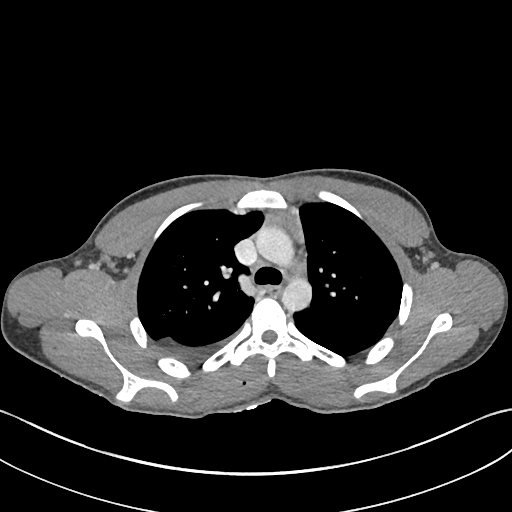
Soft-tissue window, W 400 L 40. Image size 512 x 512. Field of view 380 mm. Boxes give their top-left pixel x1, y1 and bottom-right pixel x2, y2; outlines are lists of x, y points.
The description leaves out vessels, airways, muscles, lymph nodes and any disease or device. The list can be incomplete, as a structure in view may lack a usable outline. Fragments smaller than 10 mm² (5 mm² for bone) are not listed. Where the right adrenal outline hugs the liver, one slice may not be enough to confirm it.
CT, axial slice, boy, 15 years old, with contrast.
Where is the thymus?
Outline [268, 209, 287, 209, 293, 212, 300, 223, 303, 242, 300, 242, 285, 228, 267, 222, 265, 220, 265, 215].
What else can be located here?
Right lung: outline [197, 210, 226, 210, 236, 216, 259, 212, 263, 219, 252, 233, 233, 245, 236, 260, 247, 270, 237, 274, 237, 284, 247, 297, 253, 299, 249, 314, 222, 339, 202, 345, 187, 345, 170, 335, 157, 338, 150, 335, 138, 313, 138, 284, 146, 259, 161, 234, 175, 220] with a hole [222, 263, 234, 269, 227, 280, 219, 270] with a hole [218, 290, 220, 298, 213, 302, 211, 297]
Spinal canal: x1=262 y1=329 x2=276 y2=343
Esophagus: x1=268 y1=286 x2=283 y2=295
Left lung: outline [318, 202, 334, 204, 356, 216, 387, 249, 401, 279, 399, 308, 393, 320, 374, 343, 349, 355, 341, 355, 313, 341, 296, 326, 294, 320, 294, 315, 308, 308, 312, 302, 308, 251, 300, 209, 305, 204]
Bones: outline [81, 319, 91, 320, 98, 326, 101, 330, 109, 352, 120, 365, 130, 373, 140, 378, 160, 381, 168, 384, 175, 391, 177, 398, 173, 401, 168, 393, 163, 389, 153, 386, 145, 386, 140, 388, 128, 401, 118, 399, 116, 396, 124, 384, 123, 374, 111, 360, 104, 347, 97, 339, 92, 336, 81, 336, 76, 331, 75, 325]; x1=130 y1=318 x2=146 y2=347; outline [189, 204, 199, 205, 189, 209, 176, 217, 157, 236, 155, 236, 159, 227, 171, 213, 178, 208]; x1=158 y1=358 x2=189 y2=378; outline [265, 298, 270, 298, 279, 305, 287, 325, 291, 322, 306, 338, 340, 356, 344, 364, 333, 366, 315, 355, 308, 360, 303, 360, 291, 351, 282, 351, 272, 359, 275, 362, 272, 376, 267, 372, 270, 359, 262, 353, 249, 355, 238, 365, 227, 360, 214, 370, 204, 370, 204, 363, 228, 344, 247, 323, 250, 327, 252, 326, 254, 308] with a hole [266, 329, 272, 329, 277, 334, 277, 339, 272, 344, 261, 340, 261, 334]; x1=238 y1=190 x2=286 y2=208; outline [321, 192, 328, 192, 345, 200, 357, 211, 359, 215, 341, 205, 323, 199, 320, 196]; outline [442, 313, 448, 313, 450, 315, 452, 319, 452, 324, 450, 328, 445, 331, 436, 332, 429, 339, 421, 353, 399, 373, 395, 381, 395, 391, 388, 392, 373, 390, 368, 391, 359, 397, 356, 397, 354, 395, 356, 389, 360, 386, 382, 380, 390, 376, 405, 364, 423, 345, 434, 320]; outline [385, 338, 390, 338, 393, 343, 389, 351, 375, 363, 367, 363, 366, 361, 372, 348]; x1=399 y1=284 x2=412 y2=324
Skin surface: outline [323, 168, 366, 172, 397, 184, 422, 205, 435, 234, 446, 247, 482, 258, 496, 268, 507, 287, 509, 306, 497, 336, 478, 359, 406, 397, 372, 409, 322, 413, 274, 400, 241, 411, 180, 417, 123, 409, 32, 361, 1, 336, 1, 300, 12, 280, 35, 264, 60, 258, 77, 249, 107, 212, 134, 192, 183, 176, 271, 177]